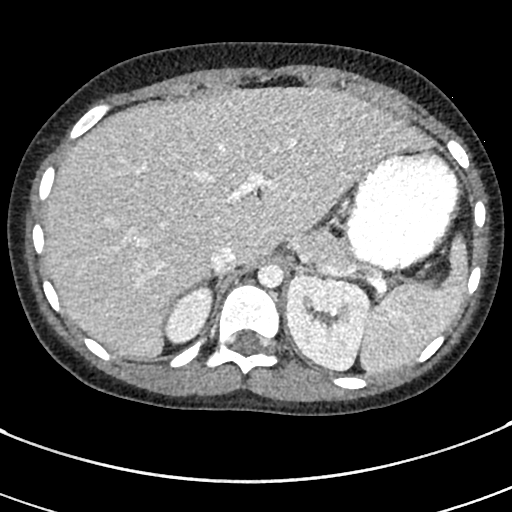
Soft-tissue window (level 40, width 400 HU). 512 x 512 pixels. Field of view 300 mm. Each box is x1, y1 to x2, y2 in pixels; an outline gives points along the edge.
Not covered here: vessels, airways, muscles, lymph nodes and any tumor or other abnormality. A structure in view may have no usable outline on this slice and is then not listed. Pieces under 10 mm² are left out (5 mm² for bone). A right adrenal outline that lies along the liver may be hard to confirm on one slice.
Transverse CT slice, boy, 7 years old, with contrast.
On this slice:
| Label | Position |
|---|---|
| Spinal canal | x1=232 y1=330 x2=261 y2=355 |
| Liver | outline [286, 87, 346, 92, 387, 110, 435, 144, 409, 147, 379, 157, 357, 175, 333, 207, 310, 228, 229, 273, 211, 268, 199, 283, 182, 292, 167, 308, 162, 321, 163, 347, 159, 356, 149, 360, 131, 359, 103, 346, 77, 325, 67, 312, 52, 279, 46, 255, 48, 199, 68, 153, 93, 127, 140, 104, 242, 88] |
| Spleen | outline [456, 231, 461, 232, 464, 238, 468, 279, 462, 301, 451, 322, 411, 359, 379, 372, 363, 370, 359, 351, 373, 308, 400, 284, 424, 282, 440, 285, 450, 271, 449, 249] |
| Stomach | outline [420, 148, 439, 153, 457, 173, 461, 200, 455, 221, 436, 251, 417, 265, 400, 271, 365, 267, 351, 255, 344, 238, 345, 221, 358, 179, 378, 161] |
| Pancreas | outline [320, 228, 325, 228, 337, 235, 342, 240, 345, 250, 350, 258, 364, 269, 343, 269, 330, 267, 308, 259, 300, 253, 294, 245, 295, 239] |
| Right adrenal gland | x1=208 y1=270 x2=225 y2=291 |
| Left adrenal gland | x1=295 y1=264 x2=322 y2=276 |
| Right kidney | x1=164 y1=286 x2=212 y2=344 |
| Left kidney | outline [299, 274, 357, 284, 367, 297, 369, 309, 357, 352, 353, 363, 343, 371, 312, 361, 301, 351, 290, 333, 286, 296, 291, 279] |
| Bones | x1=32 y1=225 x2=44 y2=252; x1=39 y1=168 x2=54 y2=199; x1=43 y1=281 x2=59 y2=310; outline [99, 106, 106, 107, 104, 113, 100, 118, 84, 132, 76, 137, 72, 137, 71, 132, 80, 119, 90, 110]; x1=85 y1=339 x2=109 y2=359; outline [198, 342, 200, 344, 197, 353, 187, 363, 180, 366, 173, 366, 171, 364, 172, 360, 176, 356]; outline [248, 285, 264, 291, 271, 298, 278, 318, 277, 330, 271, 337, 267, 338, 254, 329, 242, 328, 235, 331, 230, 336, 232, 339, 225, 340, 223, 345, 244, 357, 263, 354, 274, 357, 276, 361, 269, 366, 255, 365, 245, 373, 232, 360, 211, 366, 208, 361, 216, 352, 220, 351, 222, 344, 220, 341, 220, 318, 224, 303, 236, 288]; x1=334 y1=377 x2=365 y2=388; x1=418 y1=336 x2=443 y2=361; outline [451, 141, 457, 143, 465, 152, 468, 161, 468, 165, 466, 167, 462, 166, 452, 155, 448, 148, 448, 143]; x1=468 y1=268 x2=480 y2=293; x1=474 y1=202 x2=485 y2=226 |
| Skin surface | outline [211, 42, 312, 42, 358, 48, 386, 56, 412, 68, 436, 86, 477, 135, 495, 173, 503, 208, 504, 241, 499, 280, 487, 316, 474, 340, 457, 363, 426, 390, 390, 406, 342, 415, 284, 415, 159, 407, 116, 397, 85, 384, 59, 364, 37, 338, 18, 296, 6, 231, 14, 178, 30, 142, 72, 94, 111, 66, 156, 50] |